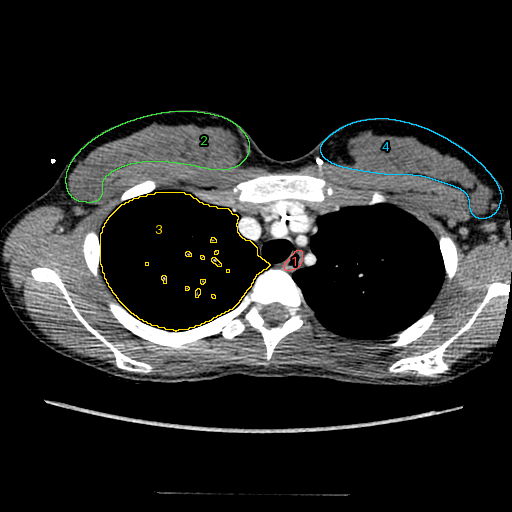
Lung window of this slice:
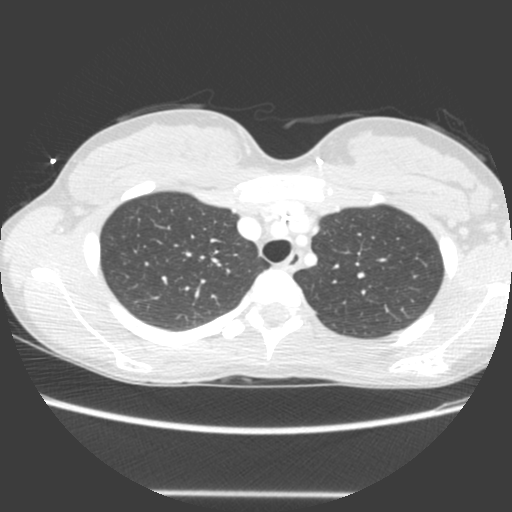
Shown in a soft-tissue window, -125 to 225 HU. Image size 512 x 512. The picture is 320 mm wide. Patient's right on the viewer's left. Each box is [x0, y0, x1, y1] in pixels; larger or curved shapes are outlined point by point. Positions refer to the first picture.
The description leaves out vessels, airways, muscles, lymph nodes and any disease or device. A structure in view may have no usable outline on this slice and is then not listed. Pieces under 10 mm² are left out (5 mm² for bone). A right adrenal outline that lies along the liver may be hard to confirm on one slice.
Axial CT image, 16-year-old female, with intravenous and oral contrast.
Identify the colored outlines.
1: esophagus
2: right breast
3: right lung
4: left breast
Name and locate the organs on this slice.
Spinal canal: [261, 303, 287, 322]
Right lung: outline 155,192 184,192 204,204 228,208 238,216 239,234 250,240 257,247 257,254 270,264 256,275 232,309 188,329 165,329 139,319 112,292 100,264 100,233 108,217 121,204; 65.6 cm²
Left lung: outline 379,204 401,210 431,233 441,255 443,278 427,308 406,327 369,339 342,335 329,329 316,316 293,276 318,261 311,243 320,229 318,222 323,216 345,208 368,208; 57.4 cm²
Esophagus: [283, 250, 302, 270]; 1.1 cm²
Right breast: outline 169,111 204,112 232,121 248,138 246,158 229,169 209,169 167,161 131,163 105,177 98,200 86,202 71,197 65,183 66,171 81,148 122,123; 35.2 cm²
Left breast: outline 375,118 395,119 427,128 472,155 499,187 501,200 496,212 486,218 475,217 462,190 428,177 351,169 331,163 322,156 320,146 330,134 352,122; 33.2 cm²
Bones: outline 41,267 49,268 57,274 73,306 90,327 120,353 132,360 147,364 150,369 148,371 135,371 132,373 123,371 117,365 116,357 111,349 78,319 62,291 52,282 39,282 34,279 31,271 35,268; [83, 233, 99, 274]; outline 270,270 281,270 290,277 300,294 299,304 294,309 290,305 287,306 278,301 263,304 250,300 233,318 238,320 244,328 231,338 225,337 219,331 193,342 184,343 182,345 184,346 181,347 165,346 137,335 125,327 111,310 113,304 153,328 170,333 185,332 235,310 246,297 251,296 259,277; outline 146,181 153,182 154,187 151,191 122,199 122,196 126,191; [237, 175, 324, 203]; outline 253,308 257,310 258,314 263,320 262,325 268,330 273,328 281,328 293,316 298,316 302,321 302,324 297,329 286,334 279,340 273,348 271,356 268,359 267,349 262,333 257,328 254,327 246,318 246,314; [372, 194, 381, 202]; outline 495,282 507,284 509,291 506,295 497,295 490,298 481,308 471,325 466,330 457,335 448,344 444,349 441,357 442,361 446,365 446,369 427,375 414,369 402,371 393,371 390,369 396,362 404,358 426,354 455,336 474,315 483,302 488,292 488,288; outline 429,315 433,317 433,320 428,328 419,337 404,345 393,345 405,330 422,318; [440, 238, 457, 277]
Skin surface: outline 172,110 201,110 224,116 242,128 262,151 281,160 301,156 337,128 367,118 390,118 424,126 471,153 499,184 510,214 510,299 486,362 460,379 429,387 367,387 314,377 252,375 228,375 208,381 163,385 124,381 104,375 61,356 41,342 21,322 1,292 1,227 47,191 70,159 94,136 131,119